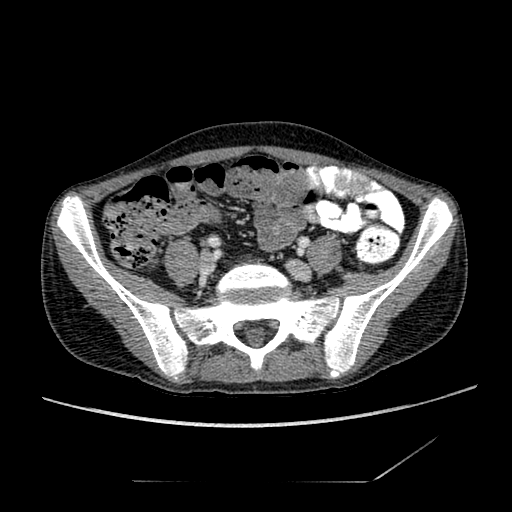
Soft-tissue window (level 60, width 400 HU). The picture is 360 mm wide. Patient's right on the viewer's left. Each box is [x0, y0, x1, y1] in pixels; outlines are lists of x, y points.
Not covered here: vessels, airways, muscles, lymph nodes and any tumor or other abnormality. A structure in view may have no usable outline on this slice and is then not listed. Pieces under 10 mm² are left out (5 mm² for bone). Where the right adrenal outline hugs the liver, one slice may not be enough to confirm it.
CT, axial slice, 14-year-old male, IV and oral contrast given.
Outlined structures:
Small intestine: outline 248,154 307,166 342,166 371,177 396,197 404,215 403,233 384,224 377,203 365,201 361,205 364,224 356,232 341,233 312,223 288,247 264,251 259,247 254,232 250,201 228,193 215,197 198,189 196,195 220,211 221,222 218,225 200,223 176,237 164,235 164,225 174,198 172,186 164,176 168,167 193,168 228,162; 68.8 cm²
Large intestine: outline 152,173 158,173 165,178 172,194 169,211 161,228 163,244 148,265 125,269 116,262 111,253 108,231 102,225 104,206 114,193; [356, 202, 400, 263]; 32.5 cm²
Bones: outline 68,196 71,198 76,196 81,201 98,257 106,271 139,299 168,308 176,333 183,340 187,352 184,356 183,369 178,373 171,375 170,371 166,373 161,369 140,323 128,305 88,263 57,224 63,202; outline 282,297 294,302 337,298 338,307 335,316 322,327 312,342 300,340 289,333 264,355 261,366 257,369 251,365 248,354 221,340 201,344 193,341 189,332 178,325 174,313 181,313 186,309 209,308 223,301 257,305 276,302 with a hole 259,318 274,318 280,324 277,333 267,344 254,349 244,345 234,335 232,326 240,320; [218, 265, 287, 292]; outline 435,198 446,204 452,218 450,224 374,310 362,332 353,363 336,376 332,376 330,373 333,369 326,360 325,341 326,335 338,320 344,300 348,296 367,293 392,280 399,273 411,255 422,220 429,204
Skin surface: outline 261,121 289,122 320,130 392,168 436,184 451,194 463,222 467,281 461,308 447,333 422,353 349,387 277,397 242,397 223,393 176,395 109,373 69,353 50,325 40,281 44,227 58,196 75,184 111,172 197,130 220,124